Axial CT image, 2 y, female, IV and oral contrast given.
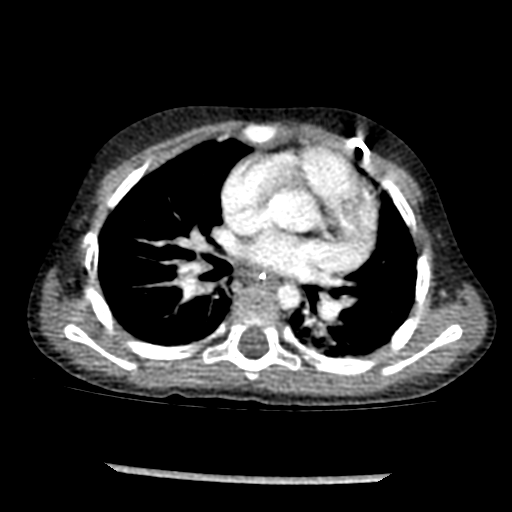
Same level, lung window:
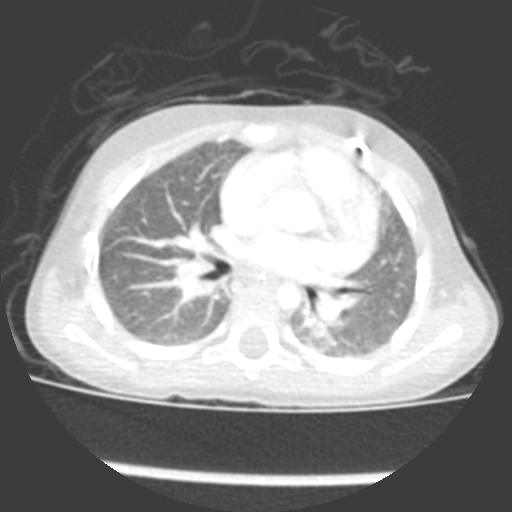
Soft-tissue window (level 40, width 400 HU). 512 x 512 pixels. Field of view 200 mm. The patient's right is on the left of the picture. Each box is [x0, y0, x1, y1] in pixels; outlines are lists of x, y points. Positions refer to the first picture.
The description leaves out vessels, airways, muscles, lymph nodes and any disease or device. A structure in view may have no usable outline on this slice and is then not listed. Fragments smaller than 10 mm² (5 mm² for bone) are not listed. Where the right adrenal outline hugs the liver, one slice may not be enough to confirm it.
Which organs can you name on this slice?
Vertebral canal, right lung, left lung, heart and esophagus.
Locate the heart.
Outline 305,145 322,146 340,153 377,194 373,250 358,268 337,279 301,281 246,261 232,251 224,229 220,198 223,184 232,169 248,156.
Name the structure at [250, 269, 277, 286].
Esophagus.
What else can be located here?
- Vertebral canal: [234, 326, 270, 357]
- Right lung: outline 230,139 247,146 249,151 235,162 221,183 220,223 213,225 207,234 194,224 187,234 170,239 136,238 138,242 156,248 177,246 194,255 190,259 173,257 159,260 160,264 174,268 174,276 142,286 178,289 180,297 171,312 174,316 181,306 205,296 211,304 225,297 229,301 227,311 210,333 198,339 154,343 134,335 112,312 100,282 98,261 102,229 122,199 144,177 203,142 221,143; [202, 257, 231, 280]
- Left lung: [305, 286, 317, 304]; outline 391,206 403,221 415,252 413,301 405,318 385,342 371,346 366,352 352,351 340,345 343,342 348,347 351,345 348,341 337,339 334,335 346,324 342,312 361,299 352,291 360,283 350,275 361,268 377,249 378,237 385,225 382,213
- Bone: outline 70,324 79,328 105,352 116,358 135,364 135,367 131,369 126,369 118,365 86,343 70,339 65,334 65,328; [84, 233, 97, 270]; [86, 289, 111, 330]; outline 146,163 147,167 138,180 114,205 108,205 107,201 128,175 134,170 138,170; [128, 342, 190, 359]; outline 236,324 245,326 237,343 238,351 245,358 249,360 257,360 269,351 268,339 264,330 267,327 272,326 277,333 277,343 288,354 296,356 299,359 300,368 294,370 286,365 274,362 257,371 250,371 238,367 228,359 220,359 211,363 206,363 204,361 204,352 208,348 215,348 223,344 228,339 232,326; [211, 325, 223, 337]; [246, 126, 273, 142]; [246, 373, 256, 378]; [283, 327, 303, 349]; outline 309,350 313,350 317,354 327,358 351,358 367,362 370,361 372,362 372,364 364,371 356,374 339,374 328,371 322,371 316,368 316,363 318,363 319,360 310,355 308,353; outline 386,180 389,180 403,196 413,214 415,222 414,226 406,222 395,204 390,191 383,186 382,183; outline 452,325 458,325 462,331 457,339 431,349 411,363 405,365 401,369 393,373 387,375 384,374 384,368 392,366 394,364 410,358 413,355 422,351 432,343 442,332; [392, 317, 418, 350]; [416, 256, 429, 309]
- Body surface (skin): outline 203,105 339,108 368,118 400,138 427,169 457,243 491,301 495,329 489,346 477,361 451,383 422,397 335,411 220,399 134,397 81,381 51,361 30,332 28,302 42,259 86,167 110,138 134,122 172,108